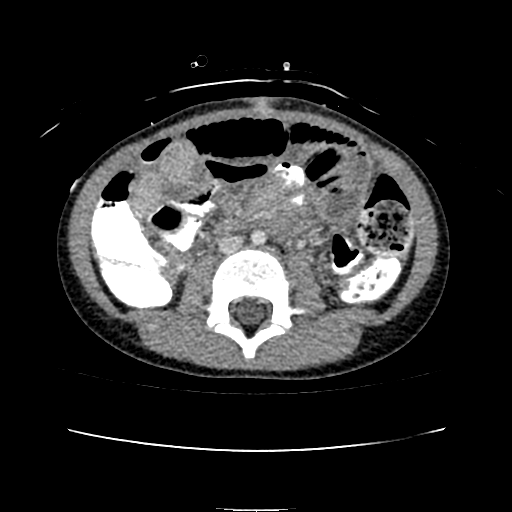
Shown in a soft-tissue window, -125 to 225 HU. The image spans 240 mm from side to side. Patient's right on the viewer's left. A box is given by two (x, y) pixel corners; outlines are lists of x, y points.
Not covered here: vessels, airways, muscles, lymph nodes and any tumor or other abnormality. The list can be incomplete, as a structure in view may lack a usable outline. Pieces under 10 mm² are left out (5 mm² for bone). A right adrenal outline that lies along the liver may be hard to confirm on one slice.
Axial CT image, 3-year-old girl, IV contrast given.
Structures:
- Small intestine: outline (231, 116) (280, 117) (318, 124) (352, 136) (364, 146) (371, 158) (364, 199) (348, 223) (326, 223) (286, 241) (278, 241) (262, 230) (220, 234) (202, 227) (185, 252) (183, 272) (172, 274) (168, 258) (149, 238) (145, 217) (132, 202) (132, 192) (139, 178) (134, 158) (146, 145) (164, 136) with a hole (301, 191) (305, 193) (305, 204) (299, 209) (290, 199)
- Large intestine: outline (126, 167) (137, 172) (130, 194) (131, 205) (143, 217) (143, 230) (148, 240) (168, 262) (166, 273) (171, 296) (166, 303) (158, 306) (137, 307) (117, 298) (102, 276) (92, 243) (92, 221) (100, 192) (115, 173); (292, 193)-(303, 207); outline (380, 170) (389, 172) (408, 197) (413, 219) (412, 243) (399, 276) (384, 295) (370, 303) (348, 304) (338, 293) (338, 278) (330, 262) (329, 239) (337, 232) (356, 240) (354, 221) (375, 174)
- Skeleton: outline (247, 251) (269, 254) (276, 259) (288, 283) (287, 305) (292, 310) (302, 310) (291, 313) (291, 325) (285, 327) (282, 334) (260, 343) (253, 357) (246, 357) (235, 340) (215, 331) (216, 324) (210, 327) (207, 323) (216, 272) (227, 258) with a hole (242, 295) (261, 296) (273, 304) (272, 324) (251, 339) (246, 339) (239, 329) (228, 323) (228, 303)
- Outer skin contour: outline (265, 95) (296, 96) (333, 108) (392, 142) (421, 169) (440, 202) (449, 239) (447, 276) (431, 316) (412, 339) (383, 359) (342, 375) (305, 381) (192, 376) (145, 363) (113, 347) (80, 318) (60, 277) (57, 233) (72, 186) (115, 144) (184, 108) (219, 99)